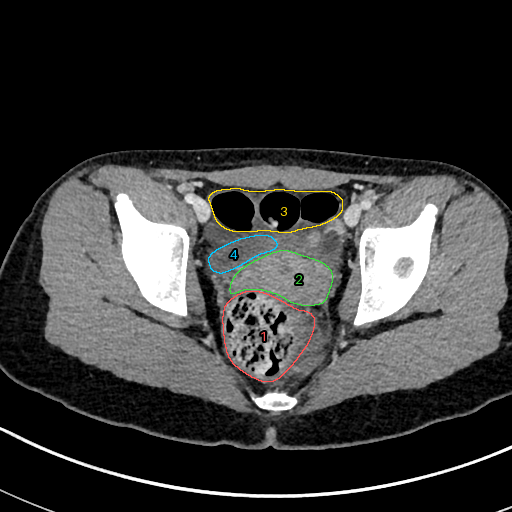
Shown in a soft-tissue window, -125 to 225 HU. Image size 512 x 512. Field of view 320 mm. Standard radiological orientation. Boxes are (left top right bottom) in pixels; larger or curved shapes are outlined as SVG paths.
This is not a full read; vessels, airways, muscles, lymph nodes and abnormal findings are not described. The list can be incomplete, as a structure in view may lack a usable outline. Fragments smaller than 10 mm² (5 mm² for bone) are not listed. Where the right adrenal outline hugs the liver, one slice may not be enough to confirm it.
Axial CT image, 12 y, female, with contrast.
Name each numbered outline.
1: rectum
2: uterus and cervix
3: large intestine
4: urinary bladder
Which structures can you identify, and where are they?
[{"structure": "large intestine", "location": ["outline M230 188L249 191H331L342 199V210L325 223L291 232L232 231L216 221L208 200L212 192Z"]},
{"structure": "urinary bladder", "location": ["outline M254 235L271 236L276 241L277 245L274 249L261 253L228 271L219 273L210 268L208 257L212 252L230 242Z"]},
{"structure": "rectum", "location": ["outline M245 291L269 294L314 317V327L307 345L293 364L273 381H261L246 374L232 363L226 352L222 323L224 306L231 298Z"]},
{"structure": "uterus and cervix", "location": ["outline M279 250L295 252L328 266L332 273V282L327 297L322 303L301 305L261 289H244L230 293V283L241 268Z"]},
{"structure": "skeleton", "location": ["outline M120 193L125 194L147 220L185 230L189 238L184 289L185 315L162 309L148 301L127 268L122 255V231L115 207Z", "outline M269 393H282L290 398H294L296 402L288 409L275 410L260 407L256 403L255 399L261 398Z", "outline M428 204L434 205L437 211L427 269L417 289L393 313L356 325L354 320L362 293L359 243L363 232L367 228L408 226Z"]},
{"structure": "outer skin contour", "location": ["outline M245 146L311 148L443 162L469 172L508 204L511 209L510 397L467 417L438 423L400 439L349 449L293 453L275 449L193 447L131 429L111 427L72 413L50 399L19 387L1 374V257L36 201L57 179L84 160L108 152Z"]}]